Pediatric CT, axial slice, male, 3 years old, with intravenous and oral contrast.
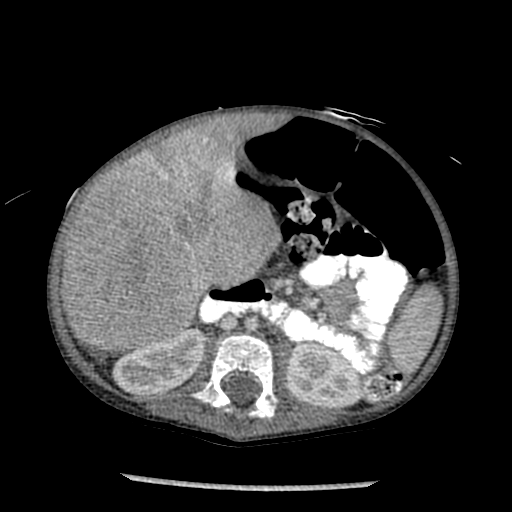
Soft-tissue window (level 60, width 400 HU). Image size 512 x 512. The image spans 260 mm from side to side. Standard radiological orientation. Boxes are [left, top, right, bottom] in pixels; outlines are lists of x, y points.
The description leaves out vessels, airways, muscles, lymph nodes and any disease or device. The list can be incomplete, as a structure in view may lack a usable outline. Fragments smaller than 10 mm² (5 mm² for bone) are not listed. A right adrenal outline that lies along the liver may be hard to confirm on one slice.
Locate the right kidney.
Outline 189,329 201,331 205,348 197,369 181,384 160,393 135,394 126,391 115,381 113,367 119,358 141,348 161,344; 10.4 cm².
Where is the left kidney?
Outline 301,342 321,345 340,355 360,379 362,387 360,398 342,406 317,405 294,398 286,386 286,367 291,351; 9.9 cm².
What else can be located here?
- Liver: outline 247,113 291,117 273,131 242,141 235,151 235,179 245,189 264,199 275,218 280,232 276,249 248,279 230,287 210,288 198,302 191,323 185,329 125,350 84,347 66,318 61,278 74,218 85,196 110,168 154,142 206,120; 89.7 cm²
- Spleen: outline 427,281 435,283 443,296 444,310 441,323 417,368 411,373 403,373 392,361 388,349 387,333 417,287; 8.7 cm²
- Duodenum: outline 257,275 262,277 283,302 323,324 333,326 337,332 335,341 330,345 324,345 304,338 291,340 259,313 243,316 228,313 213,323 204,323 199,318 200,305 209,290 233,289; 10.5 cm²
- Small intestine: outline 384,252 403,268 407,283 389,318 379,364 367,373 360,373 335,349 340,337 339,324 326,303 303,282 300,274 305,263 322,256 376,257; 19.6 cm²
- Large intestine: outline 297,115 325,120 355,132 408,171 441,231 444,245 441,266 413,277 398,259 389,256 384,242 371,256 321,253 302,264 296,264 288,257 273,204 238,178 238,149 247,141 279,131; outline 379,369 394,369 400,371 405,377 405,383 403,390 399,395 380,405 369,406 362,400 364,382 369,376; 56.7 cm²
- Bones: outline 231,336 249,336 260,340 267,346 271,358 271,389 273,395 280,401 273,415 261,417 257,414 251,414 258,409 256,402 263,387 260,378 249,369 235,367 220,378 219,386 229,400 224,405 214,406 209,401 194,396 199,392 202,395 204,394 206,385 212,377 213,363 218,355 219,348 223,346 221,343
- Skin surface: outline 261,104 285,106 302,112 331,112 352,118 389,143 426,183 448,223 458,258 458,309 445,354 427,383 398,409 374,421 328,431 259,441 232,441 119,411 97,398 75,377 64,361 51,330 46,302 47,270 66,205 78,187 100,166 146,134 199,112